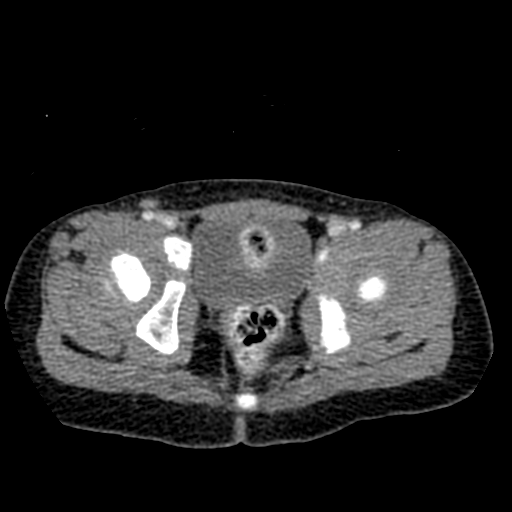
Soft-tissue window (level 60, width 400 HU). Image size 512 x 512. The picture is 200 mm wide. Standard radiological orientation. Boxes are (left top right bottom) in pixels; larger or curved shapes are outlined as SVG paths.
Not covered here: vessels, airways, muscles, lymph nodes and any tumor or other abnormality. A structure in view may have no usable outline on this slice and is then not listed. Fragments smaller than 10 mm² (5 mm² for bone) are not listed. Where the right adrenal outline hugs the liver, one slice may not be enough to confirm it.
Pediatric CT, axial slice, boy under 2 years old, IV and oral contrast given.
On this slice:
The upper right femur is at (103 252 151 302). Bladder: outline M257 216L297 222L311 238L309 277L291 307V316L270 301H241L217 308L202 302L196 295L192 275L193 229L209 220L238 223Z. Rectum: outline M242 303L250 305L272 304L284 313L286 320L282 338L264 359L258 371L251 375L243 372L239 367L220 328V320L223 315Z. Large bowel: (238 223 273 270). Upper left femur at (356 275 388 301). Remaining bones at outline M170 280L182 282L185 288L177 308V348L171 353H163L139 337L136 334V326L143 316L161 299L166 284Z; (164 237 191 269); (238 395 255 407); (319 296 349 353). The body surface (skin) is at outline M211 178L281 180L378 200L402 208L444 233L471 268L491 326L490 354L473 388L457 402L439 409L364 421L318 439L276 446L183 448L89 431L61 419L32 379L3 304L6 286L23 249L44 226L78 208L171 183Z.